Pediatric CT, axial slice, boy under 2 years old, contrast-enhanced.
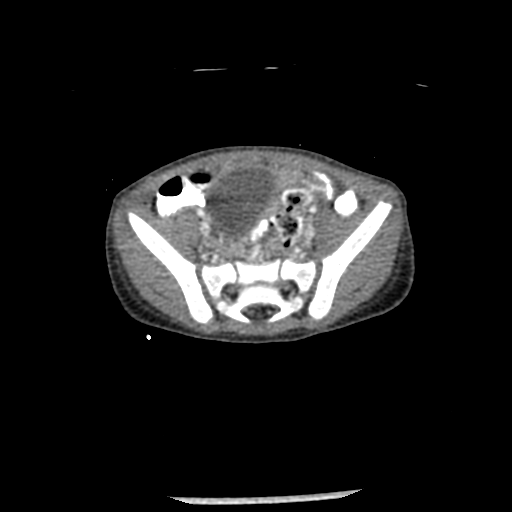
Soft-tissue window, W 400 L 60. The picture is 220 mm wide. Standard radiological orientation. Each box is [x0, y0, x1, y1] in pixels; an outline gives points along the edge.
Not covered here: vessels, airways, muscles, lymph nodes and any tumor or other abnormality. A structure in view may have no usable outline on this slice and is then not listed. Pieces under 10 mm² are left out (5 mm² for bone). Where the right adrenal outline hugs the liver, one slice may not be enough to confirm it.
Structures:
Small bowel at outline 218,161 233,163 230,167 227,167 222,170 204,190 197,185 185,172 197,166; [202, 230, 243, 257]; outline 270,163 282,164 297,168 303,171 303,175 298,182 287,185 279,190 278,193 280,203 278,207 269,213 265,214 264,213 272,203 279,185 275,173 267,165. The large bowel is at [154, 172, 205, 218]; outline 312,170 322,170 333,177 337,187 333,199 314,201 309,206 301,235 289,255 267,257 257,261 245,259 243,249 246,238 256,230 262,217 273,213 282,205 280,192 298,184. Bladder at outline 245,164 258,164 266,167 273,174 277,185 270,203 259,216 252,230 228,233 216,224 210,213 209,191 212,183 221,174. Bone at outline 130,213 147,223 182,257 195,266 194,271 201,287 201,292 212,314 206,322 198,321 192,316 182,289 173,274 137,236 129,220; [202, 263, 236, 297]; outline 252,286 264,286 273,288 285,302 291,302 296,298 300,298 301,305 284,317 274,321 270,321 270,319 278,313 281,308 278,305 269,302 253,302 244,306 240,310 240,313 248,320 246,322 237,320 227,315 218,308 219,302 224,302 228,306 234,304 238,300 242,291 245,288; [236, 260, 279, 284]; [280, 260, 315, 291]; outline 380,201 391,206 387,215 369,241 346,266 336,284 328,311 320,318 313,317 309,312 309,307 321,276 322,260 331,255 349,237. The body surface (skin) is at outline 222,146 301,148 389,181 405,202 415,254 413,279 405,296 388,311 364,321 310,337 275,343 200,339 152,327 131,316 114,292 106,261 106,226 116,197 133,182 177,160.